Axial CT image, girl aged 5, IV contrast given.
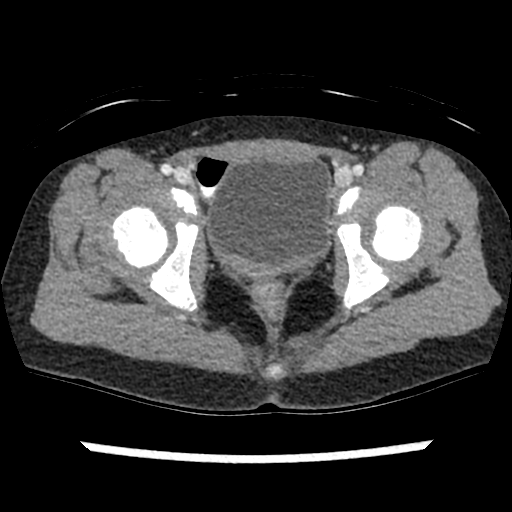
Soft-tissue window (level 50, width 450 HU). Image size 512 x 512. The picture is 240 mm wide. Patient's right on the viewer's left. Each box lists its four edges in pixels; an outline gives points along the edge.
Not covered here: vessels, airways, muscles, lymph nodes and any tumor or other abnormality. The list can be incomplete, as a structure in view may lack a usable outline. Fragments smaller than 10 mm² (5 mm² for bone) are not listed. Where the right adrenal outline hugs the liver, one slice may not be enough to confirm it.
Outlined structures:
Small bowel at outline (204, 155) (228, 160) (230, 162) (213, 190) (210, 199) (207, 203) (205, 203) (200, 196) (193, 172) (196, 160); area 2.4 cm². Bladder at outline (258, 158) (318, 158) (326, 164) (332, 183) (332, 214) (326, 252) (307, 261) (262, 267) (236, 261) (214, 251) (206, 231) (212, 196) (234, 162); area 26.5 cm². Rectum at left=249, top=279, right=286, bottom=322; area 2.6 cm². The uterus with cervix is at outline (226, 261) (236, 262) (247, 266) (262, 269) (280, 269) (293, 266) (297, 266) (298, 269) (295, 272) (285, 276) (250, 278) (241, 275) (230, 268) (225, 263); area 1.5 cm². Head of the right femur: outline (135, 206) (141, 206) (150, 210) (162, 224) (167, 236) (167, 245) (164, 253) (156, 261) (146, 266) (135, 266) (129, 263) (110, 236) (110, 228) (115, 219) (124, 210); area 5.7 cm². Head of the left femur: left=372, top=206, right=421, bottom=260; area 4.8 cm². The remaining bones are at outline (180, 222) (192, 224) (197, 228) (189, 262) (189, 284) (195, 299) (193, 309) (173, 305) (150, 285) (152, 275) (163, 265) (176, 247) (176, 225); left=172, top=188, right=195, bottom=213; left=338, top=188, right=358, bottom=212; outline (351, 223) (355, 223) (359, 226) (359, 242) (371, 259) (381, 268) (387, 278) (387, 282) (367, 298) (349, 307) (344, 302) (344, 294) (349, 280) (348, 261) (338, 235) (338, 229) (344, 224). Body surface (skin): outline (228, 115) (299, 116) (385, 130) (439, 143) (472, 162) (510, 214) (510, 302) (486, 359) (469, 370) (377, 401) (323, 410) (271, 407) (246, 411) (187, 409) (139, 399) (81, 381) (47, 377) (33, 370) (18, 348) (1, 301) (1, 267) (39, 184) (56, 167) (82, 154) (196, 120).